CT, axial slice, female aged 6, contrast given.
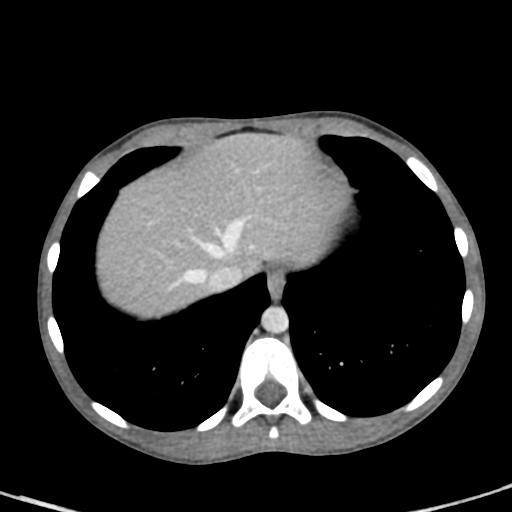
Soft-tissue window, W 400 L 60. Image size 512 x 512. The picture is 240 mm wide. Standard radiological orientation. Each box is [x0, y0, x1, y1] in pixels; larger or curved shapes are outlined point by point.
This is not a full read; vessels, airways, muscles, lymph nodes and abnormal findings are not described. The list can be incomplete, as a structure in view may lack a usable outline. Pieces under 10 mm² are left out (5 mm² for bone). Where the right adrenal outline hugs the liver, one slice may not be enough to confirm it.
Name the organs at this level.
Right lung, liver, spinal canal, esophagus and left lung.
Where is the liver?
Outline 244,132 279,134 312,142 318,147 324,164 341,171 349,186 353,213 333,247 303,269 290,271 282,263 269,262 221,291 154,317 135,315 108,301 98,285 96,245 104,221 118,196 151,176 181,165 206,144 223,136; 70.9 cm².
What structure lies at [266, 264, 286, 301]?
Esophagus.
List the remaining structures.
- Right lung: outline 161,146 177,149 177,152 119,187 99,226 93,245 92,265 98,296 120,316 136,324 148,324 176,316 260,274 265,278 269,295 268,305 243,345 235,379 225,402 197,424 171,431 133,423 84,390 68,363 52,303 60,242 76,203 127,154; 56.0 cm²
- Spinal canal: [255, 380, 284, 405]
- Left lung: outline 326,136 366,138 394,154 441,203 463,267 465,284 461,298 461,322 449,360 408,401 376,415 343,413 316,394 296,358 290,337 290,316 282,301 291,276 327,264 346,252 366,230 361,189 322,148 320,141; 70.9 cm²
- Bones: [47, 243, 59, 271]; [48, 317, 62, 351]; [78, 172, 98, 196]; [92, 403, 126, 427]; [198, 408, 225, 430]; outline 261,338 274,338 288,348 298,375 299,399 310,415 306,423 301,423 288,413 282,412 278,414 258,413 239,426 233,424 233,418 243,403 240,373 244,353 249,345 with a hole 268,372 283,384 288,392 273,410 262,405 253,395 255,387; [270, 428, 277, 437]; [316, 401, 345, 421]; outline 438,378 441,379 441,384 437,390 422,404 413,409 408,410 406,408 417,395 431,382; [407, 157, 437, 190]; [455, 228, 468, 255]; [462, 290, 473, 322]
- Skin surface: outline 322,110 363,117 408,142 439,175 471,228 481,263 484,310 469,359 451,391 427,416 403,433 378,445 344,455 273,452 224,463 187,465 143,453 99,429 80,412 64,390 46,353 40,329 39,287 44,247 80,172 114,142 158,120 175,117 247,118